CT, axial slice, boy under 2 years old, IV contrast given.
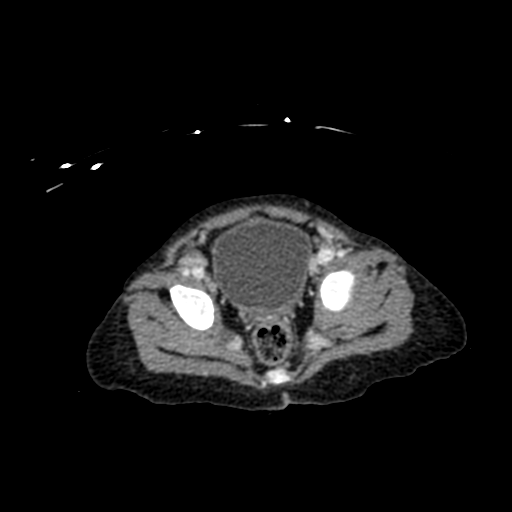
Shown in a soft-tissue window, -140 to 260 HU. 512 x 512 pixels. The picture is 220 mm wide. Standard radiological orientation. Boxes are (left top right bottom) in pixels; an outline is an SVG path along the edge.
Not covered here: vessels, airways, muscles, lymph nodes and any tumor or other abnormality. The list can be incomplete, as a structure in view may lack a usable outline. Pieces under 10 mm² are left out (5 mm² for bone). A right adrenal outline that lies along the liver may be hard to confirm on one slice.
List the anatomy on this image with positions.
Small bowel at (182 244 193 254). The bladder is at outline M253 216L297 227L309 238L310 251L303 286L296 303L286 311L249 314L234 305L218 283L212 258L213 241Z; area 14.2 cm². Rectum at outline M292 309L294 311V317L291 322L293 328L292 344L288 357L279 364L263 363L259 359L251 341L250 329L254 319L257 317L282 314Z; area 3.5 cm². The bone is at outline M175 285H181L200 290L210 298L214 310L213 321L209 327L202 330L196 329L189 325L182 318L173 304L170 293V289Z; (269 371 288 382); outline M339 271L349 272L353 276V283L350 288L348 300L343 307L339 310H331L323 304L320 295V288L322 282L329 274Z. Body surface (skin) at outline M269 193L291 194L313 201L394 249L456 307L465 328L461 346L443 359L383 381L346 401L302 405L272 413H251L203 403H159L106 388L96 382L87 365L88 344L131 273L181 223L201 209L231 198Z.